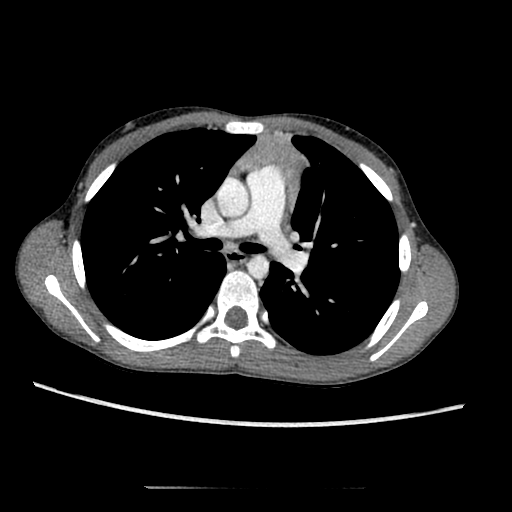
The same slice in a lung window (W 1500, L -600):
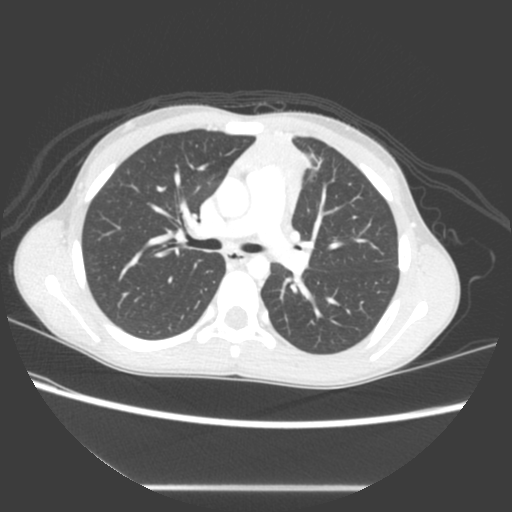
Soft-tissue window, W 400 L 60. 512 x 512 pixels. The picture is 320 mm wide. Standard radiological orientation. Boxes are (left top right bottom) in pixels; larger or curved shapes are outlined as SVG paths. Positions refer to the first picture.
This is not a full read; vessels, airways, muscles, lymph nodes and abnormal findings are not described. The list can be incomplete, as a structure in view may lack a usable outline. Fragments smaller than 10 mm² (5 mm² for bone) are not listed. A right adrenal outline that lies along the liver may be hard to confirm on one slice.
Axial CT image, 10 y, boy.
On this slice:
| Structure | Location |
|---|---|
| Right lung | outline M195 128L253 136L254 141L231 164L217 188L200 205L198 214L191 213L184 201L179 205L184 229L179 227L175 232L169 229L163 235L152 237L147 244H160L171 238L183 244L188 236L197 240L214 238L220 242V247L204 251L218 252L225 261V272L205 310L188 329L162 339H143L113 323L90 292L82 255L84 218L92 199L131 154L163 134Z with a hole M176 172L180 175L178 186L173 178Z with a hole M137 253L140 254L138 260L122 274L121 271Z; 87.7 cm² |
| Esophagus | outline M226 251H238L248 255V258L242 265L236 266L226 257Z; 1.0 cm² |
| Spinal canal | outline M234 306L241 307L247 315L246 322L238 328L232 327L226 320L228 310Z |
| Thymus | outline M268 133L288 135L289 142L307 161V167L301 172L299 177L298 193L291 211L286 180L282 168L278 163H268L251 171L243 172L236 177L229 176V172L234 164L256 142V137L260 134Z; 9.4 cm² |
| Left lung | outline M296 136L316 138L356 166L389 205L397 229L399 280L395 292L371 331L358 343L336 353H309L294 346L272 326L260 296L270 274V264L276 262L292 274L283 284L291 282L289 287L294 292L299 289L308 300L312 298L302 280V273L308 267L322 221L326 189L321 192L311 238L303 241L292 226V215L302 188L304 171L312 164L311 157L293 143Z; 72.0 cm² |
| Bones | outline M49 275H53L56 278L63 296L77 311L89 329L98 337V341H96L86 331L70 309L61 300L48 291L45 284V279Z; outline M76 241L80 248L84 272V283L82 287L78 283L73 270L72 248L74 242Z; outline M111 165H113V169L109 176L97 191L89 199L86 200V194L95 179L106 168Z; outline M107 325L112 326L134 338L146 341L167 340L184 334L194 328V331L188 339L172 346L151 351H136L126 347L115 339L107 330Z; outline M232 272H242L252 280L257 297V310L255 313L257 324L273 339L275 343L273 347H268L257 339L232 342L216 335L203 342L198 340V334L216 320L218 315V295L225 278Z with a hole M234 305L244 309L248 316V324L238 330L229 327L223 320L225 313Z; (203 307 213 320); outline M230 122H256L262 126V129L258 132H233L228 130L226 127Z; (231 346 239 356); (263 312 267 320); outline M361 164L370 168L383 180L391 192L392 198L390 200L385 197L373 184L362 169L360 165Z; outline M396 300L399 301V307L393 321L385 333L374 344L369 346L368 345L371 341V338L376 327L389 307Z; outline M421 301H424L428 307L425 315L412 322L381 355L374 360L370 359L373 354L385 347L393 339L408 320L415 307Z; outline M404 235L406 236L410 246V263L407 269L402 270L399 266V243Z |
| Skin surface | outline M177 106L208 107L243 116L289 112L312 114L340 122L376 143L399 169L421 220L455 270L457 303L444 327L404 364L373 379L339 387L285 385L239 375L201 377L134 373L108 365L59 337L34 311L18 286L15 261L23 240L63 203L90 154L110 133L135 118Z |